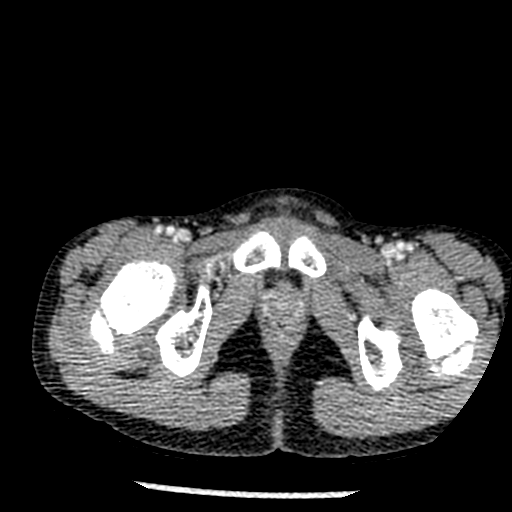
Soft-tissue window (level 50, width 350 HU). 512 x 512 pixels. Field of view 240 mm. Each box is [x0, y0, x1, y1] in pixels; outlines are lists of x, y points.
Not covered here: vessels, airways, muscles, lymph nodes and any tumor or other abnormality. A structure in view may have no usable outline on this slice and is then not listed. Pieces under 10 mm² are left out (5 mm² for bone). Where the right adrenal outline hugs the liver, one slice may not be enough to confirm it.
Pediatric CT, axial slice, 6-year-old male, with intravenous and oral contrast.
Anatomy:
[{"structure": "right proximal femur", "location": ["outline 135,259 151,260 170,268 173,275 171,296 163,310 136,331 128,335 113,333 109,337 113,351 108,351 92,334 96,308 106,288 121,270"]},
{"structure": "rectum", "location": ["[261, 319, 302, 363]"]},
{"structure": "prostate", "location": ["[261, 289, 305, 319]"]},
{"structure": "left proximal femur", "location": ["outline 425,289 436,289 449,295 477,324 479,330 474,353 468,365 459,373 440,376 433,370 434,360 426,352 412,315 412,300 415,294"]},
{"structure": "other bones", "location": ["outline 200,286 208,291 212,313 198,364 190,373 179,376 163,364 156,335 159,329 180,310 187,313 193,308", "[233, 232, 280, 273]", "[288, 236, 326, 277]", "[357, 316, 402, 390]"]},
{"structure": "skin surface", "location": ["outline 270,188 299,188 322,194 372,223 396,226 442,224 464,228 489,238 510,253 510,302 491,355 465,402 437,435 411,449 367,457 324,459 288,454 200,456 153,447 122,435 65,406 43,387 32,362 34,315 48,267 67,241 91,226 114,218 194,213"]}]